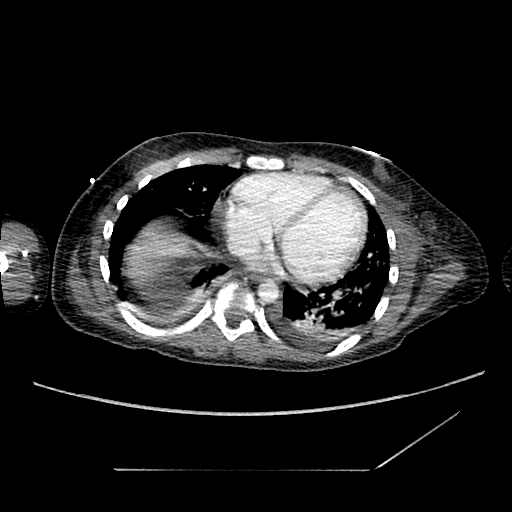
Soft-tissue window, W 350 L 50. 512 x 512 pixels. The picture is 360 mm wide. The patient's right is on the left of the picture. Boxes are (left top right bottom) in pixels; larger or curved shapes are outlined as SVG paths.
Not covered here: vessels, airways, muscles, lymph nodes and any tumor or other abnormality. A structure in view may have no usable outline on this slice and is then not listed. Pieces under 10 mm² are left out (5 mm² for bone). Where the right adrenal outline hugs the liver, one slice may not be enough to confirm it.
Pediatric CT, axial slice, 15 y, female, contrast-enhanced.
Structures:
- Right lung: outline M200 164L225 165L238 170L239 175L217 197L203 225L204 234L201 238L192 236L186 230L184 221L173 215L158 216L141 227L124 248L120 268L121 284L125 291L122 295L119 286L111 278L108 251L115 223L123 208L136 192L152 180L179 168Z; outline M213 264L222 265L224 267L223 271L210 279H206L198 285H193V278L201 270Z
- Right breast: outline M182 132H194L204 135L207 137L208 141L205 145L200 147L164 156L131 173H124L122 171V159L137 146L159 136Z
- Liver: outline M155 220L167 222L187 236L190 241V248L154 279L136 283L126 277L124 259L136 237L148 224Z
- Heart: outline M264 171L300 172L327 178L346 186L360 199L367 215L365 241L354 263L338 278L318 285H300L236 266L218 252L210 225L218 196L237 178Z
- Spinal canal: outline M232 307L239 308L242 310L243 317L239 321H230L227 319L226 310Z
- Esophagus: (248 273 265 281)
- Left breast: outline M325 144L361 148L389 160L404 171L410 178L412 182L411 192L409 194H402L392 191L349 167L324 159L320 153L322 146Z
- Left lung: outline M369 208L376 212L385 230L389 256L387 281L373 312L366 321L351 326L330 327L324 320L326 314H335L336 303L350 291L345 286L333 289L331 287L358 266L368 234Z
- Bones: (0 251 8 272); (100 256 109 281); (103 220 112 238); (117 196 127 209); (119 303 135 311); outline M121 309L126 310L136 319L147 326L157 330H164L166 333L154 336L137 331L126 321L122 315Z; (138 175 151 187); outline M207 301H209L211 308V313L209 315L191 329L180 333H169L190 321L201 310Z; (178 158 190 166); outline M230 284L236 285V287L232 291V298L229 300L228 306L223 311L225 326L228 329L236 330L244 320H249L253 326V329L251 331L241 333L233 340H229L212 319L215 314L214 306L218 298V294L221 290Z; outline M248 294L251 295L253 304L256 309L258 311L260 310V308L263 309L265 322L277 339L272 338L262 329L254 314L255 311H250L245 307L247 304L245 301L247 298L246 295Z; outline M251 157L264 158L266 160H280L283 165L281 167L271 169L267 167H252L248 163V159Z; outline M353 335H358L359 339L351 347L335 355H328L340 343Z; outline M349 178H353L358 181L370 192L374 199L373 203L352 185Z; (375 298 388 319); (387 229 395 248); (389 266 398 282)
- Skin surface: outline M181 132L225 134L262 142H329L383 156L455 213L474 233L489 268V280L484 291L473 301L455 307L418 328L389 353L324 371L239 369L188 363L154 351L124 347L79 331L49 303L25 315L12 314L1 296V221L8 216L23 218L52 243L78 198L115 160L146 140Z; (502 250 511 277)